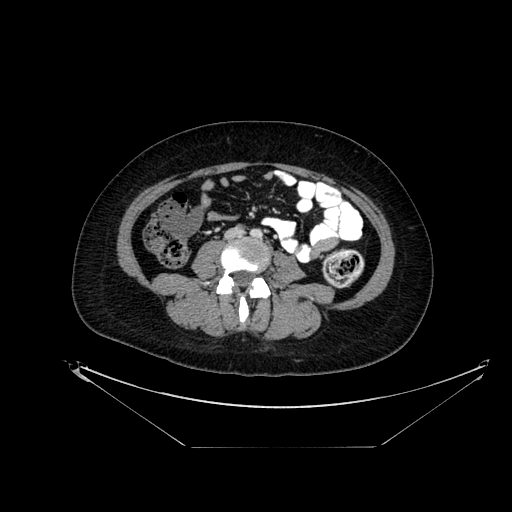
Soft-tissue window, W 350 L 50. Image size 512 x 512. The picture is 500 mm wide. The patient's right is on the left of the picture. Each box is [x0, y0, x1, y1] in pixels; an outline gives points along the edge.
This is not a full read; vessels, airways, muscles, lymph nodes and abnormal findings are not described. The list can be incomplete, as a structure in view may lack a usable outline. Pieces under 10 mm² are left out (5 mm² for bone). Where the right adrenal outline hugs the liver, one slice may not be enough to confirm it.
Axial CT image, girl, 16 years old, IV and oral contrast given.
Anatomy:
- Large intestine: outline 179,189 186,192 188,196 185,225 188,234 187,247 189,254 186,262 181,267 171,269 162,265 156,256 145,247 142,240 142,231 148,223 151,214 158,208 158,205; [322, 248, 364, 287]
- Small intestine: outline 202,192 204,192 207,195 211,200 211,203 203,213 201,224 197,230 190,236 188,234 186,224 186,216 194,207 198,206 201,203 200,197; [200, 179, 214, 190]; [206, 210, 239, 220]; [220, 177, 228, 186]; [231, 175, 246, 181]; outline 272,170 286,172 298,181 313,183 320,181 337,189 341,197 359,212 363,224 361,236 350,241 339,239 332,250 324,251 315,259 304,263 287,252 282,247 276,231 269,225 262,224 261,219 270,216 296,222 291,236 301,244 304,242 309,244 309,233 323,220 325,208 321,207 313,197 312,207 305,212 299,211 296,207 296,202 300,199 297,192 298,183 296,181 289,186 275,174 269,179 264,178 263,175
- Skeleton: outline 226,249 235,250 240,258 249,264 256,266 256,269 236,269 229,272 228,275 232,279 233,285 229,293 222,294 217,293 216,290 219,281 225,273 225,268 221,261 221,255; [238, 297, 248, 322]; [250, 277, 269, 298]
- Outer skin contour: outline 231,120 280,120 331,130 367,148 398,178 423,222 433,257 433,285 427,308 414,334 398,351 371,365 339,373 249,377 177,365 103,337 81,320 72,299 74,255 86,216 104,187 135,156 153,144 190,128